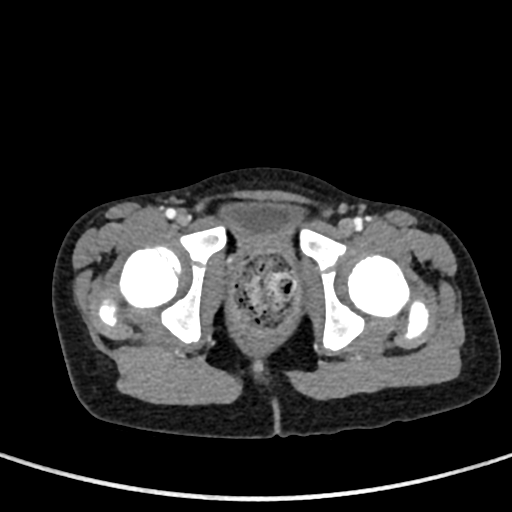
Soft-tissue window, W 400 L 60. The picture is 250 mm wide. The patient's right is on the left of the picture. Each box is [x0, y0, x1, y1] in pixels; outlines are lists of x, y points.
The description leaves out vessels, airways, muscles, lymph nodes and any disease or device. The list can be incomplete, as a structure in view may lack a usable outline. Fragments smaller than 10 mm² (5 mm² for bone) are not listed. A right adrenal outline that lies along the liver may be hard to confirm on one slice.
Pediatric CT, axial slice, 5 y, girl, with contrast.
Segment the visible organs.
[{"structure": "right proximal femur", "location": ["[99, 299, 116, 325]", "outline 157,246 169,250 179,262 180,271 176,275 177,289 173,296 164,303 151,307 138,307 131,304 122,293 120,288 122,270 126,260 133,252"]},
{"structure": "urinary bladder", "location": ["[218, 202, 304, 236]"]},
{"structure": "rectum", "location": ["outline 266,247 282,251 293,263 299,282 298,304 292,319 280,331 269,336 254,336 243,331 235,321 229,304 229,288 241,259 254,250"]},
{"structure": "uterus and cervix", "location": ["[247, 237, 283, 248]"]},
{"structure": "left proximal femur", "location": ["outline 371,256 382,256 393,261 401,271 407,285 407,299 394,315 378,316 368,313 359,309 350,298 348,292 349,276 358,262", "[405, 301, 428, 338]"]},
{"structure": "other bones", "location": ["outline 194,265 205,269 202,278 199,301 200,336 197,341 186,343 173,334 162,323 161,314 164,310 182,299 188,293 192,285 192,266", "[180, 226, 225, 264]", "outline 303,229 311,230 344,245 346,248 345,251 337,257 333,265 327,267 324,270 321,270 318,262 311,256 306,255 301,248 300,233", "outline 332,271 335,273 333,278 333,290 335,296 341,304 346,306 364,321 364,326 361,332 345,346 337,350 327,348 323,343 326,308 322,274"]},
{"structure": "skin surface", "location": ["outline 256,167 303,172 356,196 420,210 450,228 471,257 495,325 500,368 493,386 467,405 422,419 373,429 270,439 209,439 154,433 108,423 90,413 70,382 52,309 54,265 71,226 92,208 113,200 170,190 230,170"]}]